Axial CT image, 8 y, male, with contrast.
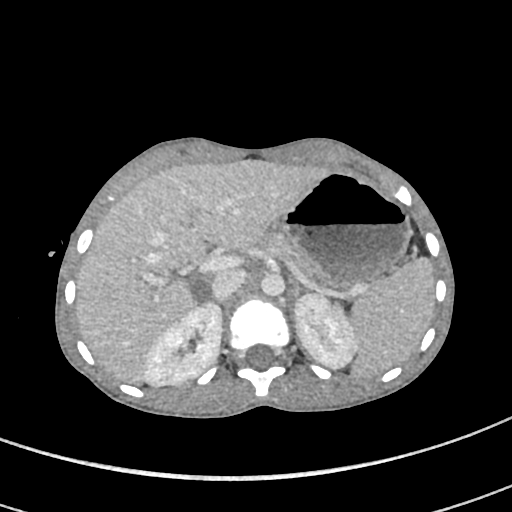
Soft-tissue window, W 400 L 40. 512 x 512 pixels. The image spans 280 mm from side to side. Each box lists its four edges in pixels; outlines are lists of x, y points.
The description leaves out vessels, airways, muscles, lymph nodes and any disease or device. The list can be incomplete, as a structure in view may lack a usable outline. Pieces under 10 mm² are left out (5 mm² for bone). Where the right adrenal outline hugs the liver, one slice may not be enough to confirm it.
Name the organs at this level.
Spinal canal, liver, gallbladder, spleen, stomach, pancreas, left adrenal gland, right kidney and left kidney.
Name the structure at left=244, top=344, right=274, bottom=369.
Spinal canal.
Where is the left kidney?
Outline (313, 292) (322, 294) (330, 302) (339, 302) (353, 327) (357, 351) (353, 359) (339, 369) (326, 367) (315, 360) (297, 335) (294, 320) (295, 301) (300, 296).
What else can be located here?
- Liver: outline (245, 159) (324, 168) (327, 171) (281, 212) (246, 254) (236, 255) (215, 247) (180, 267) (176, 271) (185, 278) (194, 303) (178, 319) (160, 328) (147, 343) (140, 364) (142, 385) (114, 377) (101, 367) (89, 350) (80, 333) (76, 315) (79, 273) (100, 222) (123, 194) (154, 173) (179, 165) (221, 164)
- Gallbladder: left=188, top=276, right=212, bottom=302
- Spleen: outline (420, 256) (429, 259) (434, 284) (431, 315) (421, 339) (393, 367) (371, 377) (353, 377) (350, 370) (359, 350) (350, 319) (353, 305) (384, 278)
- Stomach: outline (334, 171) (357, 176) (376, 187) (405, 209) (412, 225) (407, 249) (395, 264) (379, 275) (343, 290) (334, 288) (323, 277) (291, 241) (282, 225) (284, 213) (317, 181)
- Pancreas: outline (269, 231) (282, 232) (324, 279) (331, 289) (320, 287) (312, 282) (292, 261) (283, 261) (268, 254) (262, 246) (262, 240) (264, 235); outline (384, 273) (386, 275) (383, 278) (375, 283) (355, 300) (351, 302) (345, 301) (345, 298) (350, 298) (363, 292) (367, 287) (365, 283) (366, 281)
- Left adrenal gland: left=288, top=276, right=309, bottom=297
- Right kidney: outline (205, 303) (216, 304) (222, 314) (221, 344) (214, 363) (183, 385) (149, 384) (143, 376) (143, 360) (151, 341) (169, 324) (178, 323) (190, 309)
- Bones: left=66, top=282, right=75, bottom=302; left=78, top=230, right=91, bottom=251; left=78, top=343, right=92, bottom=362; left=122, top=385, right=141, bottom=396; left=199, top=369, right=214, bottom=383; left=230, top=300, right=287, bottom=348; outline (273, 367) (280, 367) (283, 369) (283, 372) (276, 376) (270, 382) (267, 391) (264, 395) (258, 395) (254, 385) (248, 379) (241, 377) (239, 375) (239, 372) (245, 368) (249, 368) (257, 372) (265, 372); left=313, top=366, right=329, bottom=378; left=383, top=368, right=399, bottom=380; left=396, top=188, right=410, bottom=203; left=422, top=330, right=433, bottom=348; left=426, top=234, right=439, bottom=254; left=436, top=282, right=445, bottom=299
- Skin surface: outline (177, 138) (203, 138) (246, 149) (305, 138) (328, 138) (366, 154) (404, 178) (435, 219) (453, 270) (455, 291) (451, 321) (433, 360) (412, 381) (388, 395) (356, 407) (319, 413) (263, 406) (215, 419) (184, 419) (135, 409) (99, 389) (66, 358) (56, 333) (54, 308) (62, 257) (78, 221) (104, 183) (141, 152)